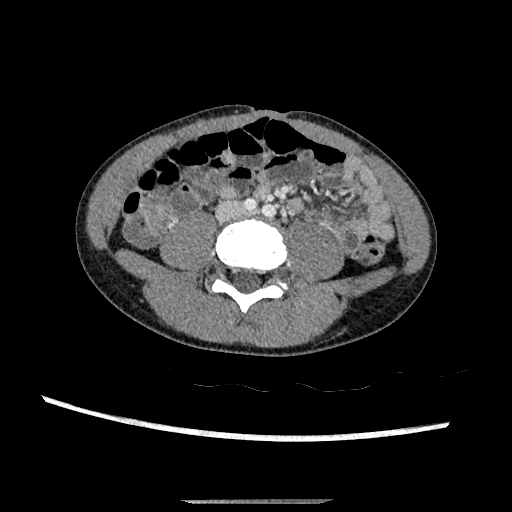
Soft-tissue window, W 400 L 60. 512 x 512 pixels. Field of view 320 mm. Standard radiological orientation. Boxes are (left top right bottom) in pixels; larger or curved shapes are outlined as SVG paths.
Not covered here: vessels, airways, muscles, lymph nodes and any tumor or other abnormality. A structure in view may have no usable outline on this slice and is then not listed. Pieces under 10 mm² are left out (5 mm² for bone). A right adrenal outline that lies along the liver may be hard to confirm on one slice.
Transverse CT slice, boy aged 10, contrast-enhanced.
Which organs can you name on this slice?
Large bowel and small bowel.
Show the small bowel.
Outline M271 118L283 120L317 142L361 157L376 176L389 205L395 230L393 239L386 241L367 231L359 244L345 253L329 226L308 221L286 205V200L300 197L309 209L328 207L343 214H356L364 208L350 187L329 188L315 180L306 184L284 183L263 200L249 195L234 199L217 197L196 211L175 218L171 194L212 159L229 149L227 131L240 128L261 141Z.
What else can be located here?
- Large bowel: outline M223 130L226 131L228 148L211 158L204 167L178 184L169 194L171 226L159 243L151 249L142 250L125 241L121 235L122 200L144 169L162 152L182 140Z; outline M263 116H268L269 119L263 128L262 139H256L241 127Z; (352 233 384 264)
- Bone: outline M217 279L234 287L243 294H249L270 285H276L281 289L282 294L278 298L263 297L251 304L247 310L243 312L240 309L238 303L229 294L224 291L214 292L212 290L211 287Z; outline M244 220L261 221L275 228L281 235L286 258L276 267L262 270L254 267L231 266L220 259L215 249L218 236L230 224Z; (279 282 286 289)
- Body surface (skin): outline M232 104L282 115L311 112L330 118L381 150L419 191L435 225V260L419 295L393 322L361 339L306 354L264 356L229 353L189 346L156 333L115 307L92 283L78 254L76 216L82 194L95 172L120 148L146 132L208 108Z